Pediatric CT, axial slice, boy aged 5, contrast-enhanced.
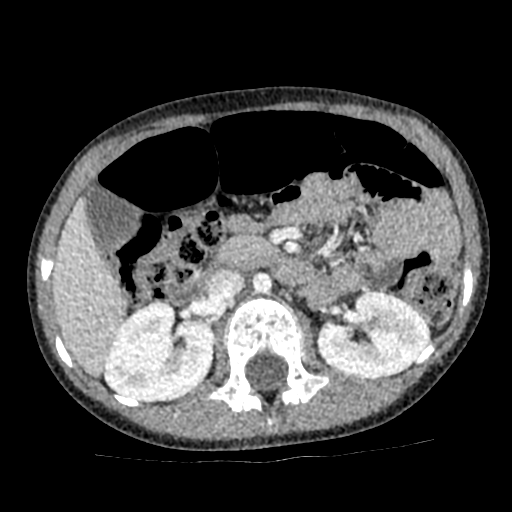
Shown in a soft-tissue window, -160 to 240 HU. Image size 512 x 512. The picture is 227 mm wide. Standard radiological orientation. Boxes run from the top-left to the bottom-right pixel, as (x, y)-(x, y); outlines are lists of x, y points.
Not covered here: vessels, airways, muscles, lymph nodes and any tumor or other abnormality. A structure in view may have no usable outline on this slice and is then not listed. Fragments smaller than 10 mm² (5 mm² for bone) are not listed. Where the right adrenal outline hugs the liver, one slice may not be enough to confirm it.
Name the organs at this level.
Liver, gallbladder, large bowel, right kidney, duodenum, pancreas, small bowel, vertebral canal and left kidney.
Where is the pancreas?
At (216, 233)-(273, 263).
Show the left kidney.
Outline (366, 292) (380, 292) (403, 300) (422, 316) (430, 329) (427, 345) (411, 364) (396, 373) (374, 379) (359, 379) (335, 370) (323, 358) (318, 347) (318, 335) (326, 321) (347, 325) (351, 330) (350, 338) (355, 342) (370, 341) (355, 305) (358, 297).
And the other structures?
Liver: outline (78, 202) (91, 241) (118, 290) (123, 308) (123, 318) (109, 344) (101, 373) (96, 378) (88, 374) (71, 354) (58, 323) (53, 298) (57, 247) (66, 221)
Gallbladder: outline (91, 184) (123, 201) (137, 214) (137, 221) (125, 241) (104, 253) (96, 247) (84, 216) (82, 194)
Large bowel: outline (258, 109) (326, 111) (335, 115) (336, 123) (340, 113) (384, 122) (418, 147) (444, 174) (445, 182) (440, 187) (430, 188) (379, 165) (353, 161) (345, 169) (343, 177) (336, 180) (323, 171) (257, 195) (217, 190) (209, 197) (224, 195) (232, 203) (223, 219) (226, 236) (207, 262) (177, 299) (157, 299) (127, 309) (102, 257) (127, 242) (138, 225) (141, 213) (103, 188) (96, 181) (97, 173) (152, 135); outline (422, 251) (428, 252) (443, 266) (458, 267) (460, 273) (453, 316) (444, 326) (437, 329) (411, 303) (392, 291) (400, 275) (403, 261)
Right kidney: outline (157, 301) (173, 309) (171, 336) (176, 346) (185, 342) (183, 327) (187, 320) (202, 320) (210, 326) (213, 333) (210, 368) (194, 388) (180, 397) (163, 401) (135, 399) (118, 393) (109, 385) (104, 377) (106, 361) (125, 322) (142, 307)
Duodenum: outline (277, 249) (279, 251) (279, 258) (272, 265) (257, 267) (245, 271) (222, 266) (218, 268) (210, 276) (207, 283) (206, 294) (203, 297) (199, 299) (192, 299) (187, 296) (186, 293) (189, 287) (200, 276) (206, 266) (214, 257) (218, 262) (226, 265) (245, 264) (270, 259)
Small bowel: outline (355, 163) (383, 168) (431, 190) (443, 188) (461, 225) (459, 256) (456, 264) (451, 266) (423, 248) (403, 258) (397, 278) (387, 291) (354, 291) (312, 310) (269, 268) (275, 266) (283, 254) (324, 268) (337, 266) (352, 251) (372, 245) (370, 227) (363, 214) (355, 208) (344, 225) (314, 228) (279, 226) (263, 234) (231, 233) (226, 228) (225, 219) (231, 212) (240, 212) (261, 220) (270, 210) (268, 199) (274, 192) (323, 173) (331, 181) (342, 180) (347, 169)
Vertebral canal: (244, 352)-(288, 391)
Bone: (42, 260)-(52, 277); (56, 340)-(70, 363); (117, 396)-(136, 405); outline (257, 299) (277, 302) (290, 313) (301, 334) (302, 366) (308, 373) (327, 381) (306, 401) (286, 402) (283, 394) (289, 387) (288, 364) (266, 345) (259, 348) (244, 366) (250, 393) (258, 399) (260, 406) (235, 411) (223, 400) (213, 398) (212, 394) (230, 376) (227, 348) (230, 322) (243, 304); (418, 346)-(432, 361); (464, 271)-(471, 302)
Body surface (skin): outline (269, 87) (334, 89) (392, 102) (421, 114) (446, 135) (475, 180) (487, 219) (489, 277) (481, 315) (461, 352) (434, 385) (403, 412) (365, 431) (314, 443) (231, 452) (184, 451) (140, 441) (101, 421) (79, 404) (56, 378) (41, 352) (32, 324) (27, 290) (28, 256) (38, 218) (56, 182) (76, 155) (95, 137) (121, 120) (182, 98)